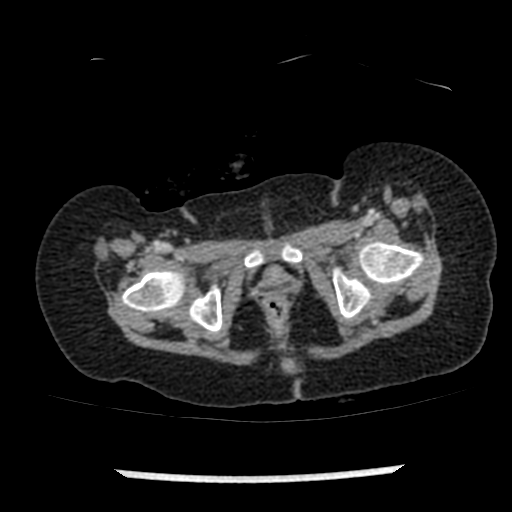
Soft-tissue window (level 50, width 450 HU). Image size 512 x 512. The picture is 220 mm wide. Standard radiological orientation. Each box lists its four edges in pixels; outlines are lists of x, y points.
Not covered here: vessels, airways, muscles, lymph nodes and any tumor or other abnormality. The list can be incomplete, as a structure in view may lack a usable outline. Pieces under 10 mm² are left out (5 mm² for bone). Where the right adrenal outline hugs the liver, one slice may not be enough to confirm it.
Transverse CT slice, female under 2 years old, with intravenous and oral contrast.
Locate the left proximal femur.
Outline (372, 242) (380, 242) (405, 250) (419, 252) (423, 257) (412, 272) (397, 280) (388, 283) (374, 281) (365, 274) (359, 258) (361, 250).
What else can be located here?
Rectum: outline (271, 294) (280, 294) (285, 296) (289, 300) (289, 315) (287, 324) (282, 331) (276, 331) (272, 329) (268, 325) (264, 317) (262, 301)
Right proximal femur: outline (153, 271) (176, 271) (185, 275) (186, 286) (180, 300) (171, 307) (156, 311) (141, 311) (125, 304) (122, 300) (122, 293) (130, 286) (139, 283) (146, 274)
Other bones: outline (214, 287) (219, 291) (221, 307) (221, 326) (216, 331) (209, 330) (193, 319) (190, 314) (190, 308) (193, 303) (198, 298) (203, 298); left=244, top=250, right=262, bottom=267; left=282, top=246, right=301, bottom=261; outline (335, 270) (338, 270) (342, 275) (349, 280) (357, 280) (366, 288) (369, 293) (369, 297) (366, 302) (351, 317) (345, 317) (340, 312) (336, 289) (333, 281)
Skin surface: outline (379, 143) (412, 144) (447, 159) (475, 187) (489, 217) (493, 232) (493, 254) (485, 278) (489, 307) (479, 344) (460, 363) (438, 373) (388, 385) (294, 400) (213, 405) (167, 395) (137, 379) (95, 377) (81, 369) (60, 344) (38, 294) (37, 262) (48, 228) (60, 210) (76, 196) (91, 188) (117, 186) (129, 191) (147, 211) (167, 212) (184, 208) (202, 196) (247, 190) (280, 176) (315, 174) (338, 181) (344, 177) (345, 163) (351, 153)